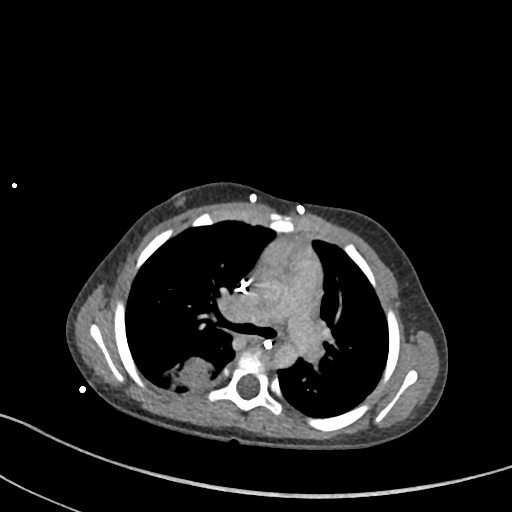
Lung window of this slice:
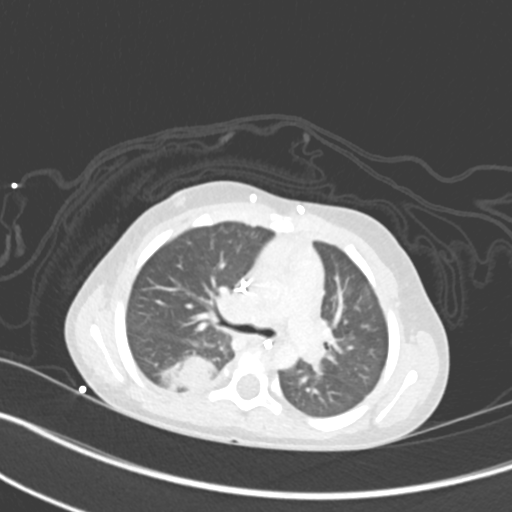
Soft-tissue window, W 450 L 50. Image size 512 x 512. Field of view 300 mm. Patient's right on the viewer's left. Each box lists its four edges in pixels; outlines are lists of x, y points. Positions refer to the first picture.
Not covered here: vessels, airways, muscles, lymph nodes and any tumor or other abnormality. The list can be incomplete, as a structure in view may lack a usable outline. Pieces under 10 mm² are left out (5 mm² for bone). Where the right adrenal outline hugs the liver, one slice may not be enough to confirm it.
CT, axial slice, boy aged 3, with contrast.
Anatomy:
Right lung: outline (219, 222) (242, 222) (273, 233) (252, 267) (235, 286) (229, 289) (220, 285) (215, 295) (210, 291) (211, 298) (206, 300) (210, 309) (193, 317) (202, 321) (197, 330) (201, 331) (209, 322) (229, 335) (233, 356) (218, 370) (209, 359) (188, 355) (165, 369) (161, 373) (164, 384) (157, 385) (140, 370) (128, 344) (126, 307) (132, 284) (144, 263) (161, 246) (186, 230); about 46.1 cm² on this slice
Heart: outline (282, 234) (294, 234) (307, 240) (321, 266) (317, 321) (312, 330) (302, 334) (287, 333) (247, 321) (238, 316) (233, 307) (233, 293) (238, 283) (251, 272) (265, 248); about 22.7 cm² on this slice
Spinal canal: left=236, top=374, right=260, bottom=398
Esophagus: outline (251, 336) (256, 336) (265, 339) (274, 339) (278, 342) (278, 346) (271, 355) (267, 355) (261, 347) (248, 345) (247, 341) (248, 338); about 1.3 cm² on this slice
Left lung: outline (317, 242) (336, 246) (363, 273) (377, 297) (387, 325) (387, 356) (375, 386) (350, 409) (326, 417) (315, 417) (297, 409) (284, 396) (278, 376) (280, 370) (291, 368) (300, 359) (310, 364) (320, 376) (321, 360) (334, 361) (326, 347) (332, 346) (342, 352) (332, 328) (320, 314) (325, 293) (324, 266) (315, 249) with a hole (336, 276) (340, 281) (344, 306) (340, 320) (333, 327) (331, 324) (337, 309); about 33.6 cm² on this slice
Skeleton: outline (93, 326) (96, 326) (99, 330) (101, 339) (109, 356) (109, 359) (121, 376) (120, 379) (114, 374) (104, 352) (92, 336) (90, 330); outline (119, 305) (123, 308) (123, 323) (127, 347) (135, 372) (142, 385) (140, 385) (128, 372) (118, 351) (115, 333) (115, 315) (116, 309); outline (167, 231) (170, 232) (169, 236) (142, 263) (138, 263) (138, 259) (144, 249) (157, 236); left=195, top=214, right=210, bottom=225; outline (246, 354) (255, 356) (259, 361) (260, 371) (267, 379) (267, 392) (270, 397) (280, 406) (280, 411) (278, 413) (275, 413) (263, 405) (258, 405) (250, 409) (243, 409) (229, 399) (213, 400) (210, 398) (210, 394) (212, 392) (220, 390) (229, 384) (235, 371) (239, 367) (241, 358) with a hole (246, 373) (255, 373) (260, 380) (259, 393) (254, 398) (249, 400) (242, 399) (238, 395) (235, 388) (237, 381); left=271, top=221, right=292, bottom=230; left=271, top=380, right=279, bottom=392; outline (363, 406) (365, 407) (365, 410) (358, 418) (351, 423) (338, 429) (325, 431) (311, 424) (313, 420) (333, 418); outline (349, 245) (355, 249) (369, 267) (373, 275) (373, 281) (371, 281) (368, 278) (358, 264) (348, 254) (346, 248); outline (412, 370) (417, 375) (415, 380) (402, 391) (388, 411) (380, 419) (378, 419) (378, 415) (395, 398) (404, 382) (404, 379); left=386, top=313, right=399, bottom=378
Outer skin contour: outline (217, 182) (246, 185) (296, 202) (352, 210) (377, 222) (395, 240) (410, 261) (441, 324) (447, 347) (443, 390) (434, 408) (417, 426) (396, 439) (370, 447) (264, 447) (207, 439) (148, 423) (112, 407) (87, 386) (66, 338) (68, 314) (80, 290) (101, 261) (146, 212) (183, 190)